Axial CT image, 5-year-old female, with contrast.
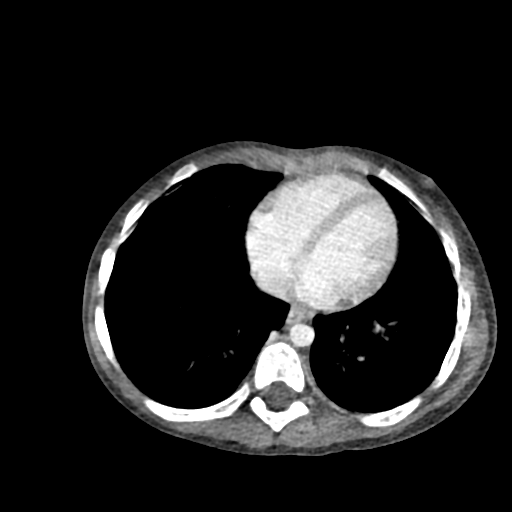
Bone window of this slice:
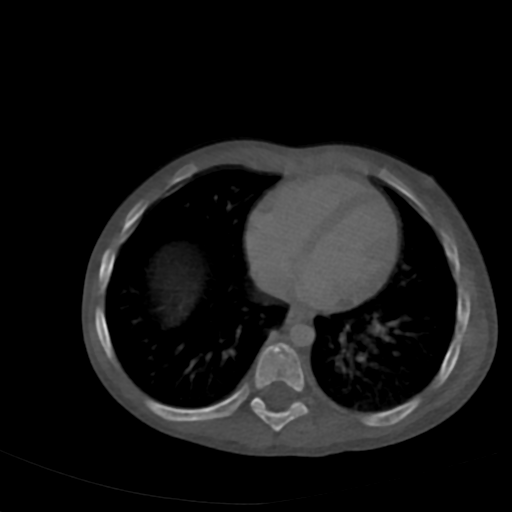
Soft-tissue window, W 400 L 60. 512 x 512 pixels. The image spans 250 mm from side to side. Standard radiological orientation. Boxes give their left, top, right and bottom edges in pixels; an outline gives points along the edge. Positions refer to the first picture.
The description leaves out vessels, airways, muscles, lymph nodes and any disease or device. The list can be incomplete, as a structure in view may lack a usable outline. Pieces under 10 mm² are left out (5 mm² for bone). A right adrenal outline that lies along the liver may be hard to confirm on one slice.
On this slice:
Right lung: outline (226, 165) (280, 176) (249, 210) (242, 240) (247, 275) (255, 297) (265, 306) (285, 304) (287, 311) (282, 323) (267, 332) (249, 368) (229, 394) (200, 407) (169, 405) (145, 393) (118, 360) (106, 322) (106, 289) (118, 251) (136, 229) (143, 214) (195, 174) with a hole (175, 261) (188, 267) (188, 274) (199, 287) (187, 315) (171, 321) (164, 309) (158, 309) (163, 304) (164, 294) (157, 286) (161, 280) (156, 276) (159, 268) with a hole (230, 347) (236, 353) (223, 360) (221, 353). Heart at outline (318, 173) (353, 176) (369, 184) (389, 205) (397, 228) (395, 260) (383, 283) (363, 301) (334, 311) (312, 309) (268, 290) (254, 273) (246, 248) (248, 222) (263, 198) (285, 182). Spinal canal at outline (275, 384) (284, 384) (290, 390) (290, 399) (283, 405) (273, 405) (267, 399) (268, 389). Esophagus at left=286, top=305, right=309, bottom=323. The left lung is at outline (383, 185) (394, 190) (435, 233) (455, 283) (455, 322) (437, 372) (418, 393) (386, 409) (360, 411) (337, 403) (324, 392) (314, 376) (310, 353) (316, 339) (314, 319) (317, 316) (345, 312) (363, 304) (385, 286) (396, 268) (402, 244) (402, 222) (395, 205) (381, 187) with a hole (374, 313) (382, 323) (400, 320) (388, 330) (392, 342) (367, 331) with a hole (347, 323) (350, 329) (346, 333) (346, 343) (348, 349) (352, 347) (353, 360) (351, 366) (348, 362) (346, 366) (352, 369) (351, 376) (347, 372) (344, 374) (334, 359) (341, 351) (337, 338) with a hole (360, 351) (368, 355) (364, 364) (354, 358). Left nipple region: left=420, top=175, right=435, bottom=188. Bones at outline (97, 307) (100, 307) (103, 312) (111, 346) (113, 360) (112, 361) (106, 355) (95, 330) (95, 311); outline (109, 248) (112, 249) (114, 254) (113, 264) (105, 287) (102, 292) (99, 292) (100, 287) (98, 275) (101, 260) (104, 252); left=122, top=202, right=146, bottom=233; outline (246, 384) (248, 389) (247, 395) (237, 407) (229, 415) (215, 417) (212, 419) (196, 421) (168, 420) (152, 411) (146, 404) (146, 400) (150, 400) (158, 404) (177, 409) (195, 410) (207, 408) (226, 400); outline (190, 166) (195, 167) (195, 170) (178, 181) (171, 183) (171, 181) (176, 175) (184, 174) (190, 169); outline (255, 397) (258, 397) (264, 403) (265, 408) (271, 412) (283, 412) (287, 410) (296, 401) (300, 401) (307, 408) (308, 411) (307, 413) (290, 420) (278, 431) (276, 431) (252, 409) (250, 403); outline (279, 342) (283, 342) (292, 348) (299, 359) (303, 372) (303, 387) (300, 391) (296, 391) (281, 379) (276, 379) (261, 388) (256, 387) (255, 373) (261, 353) (269, 345); outline (417, 398) (419, 399) (418, 404) (405, 417) (395, 423) (389, 425) (372, 426) (367, 425) (362, 421) (362, 419) (366, 416) (392, 410); outline (382, 170) (385, 170) (388, 174) (401, 182) (413, 194) (424, 207) (425, 210) (407, 195) (381, 177) (379, 174); outline (459, 288) (467, 291) (469, 294) (470, 312) (467, 321) (467, 328) (464, 332) (465, 334) (461, 341) (459, 353) (453, 369) (441, 384) (435, 386) (438, 381) (437, 378) (440, 373) (446, 354) (456, 336) (458, 323) (457, 311); left=441, top=229, right=460, bottom=275. The skin surface is at outline (235, 140) (285, 146) (343, 144) (375, 150) (424, 173) (448, 196) (468, 227) (483, 260) (493, 295) (497, 327) (495, 349) (485, 375) (452, 414) (421, 433) (380, 447) (325, 455) (251, 455) (217, 449) (165, 433) (129, 411) (107, 389) (88, 354) (82, 320) (86, 274) (101, 234) (124, 201) (163, 167) (195, 150).